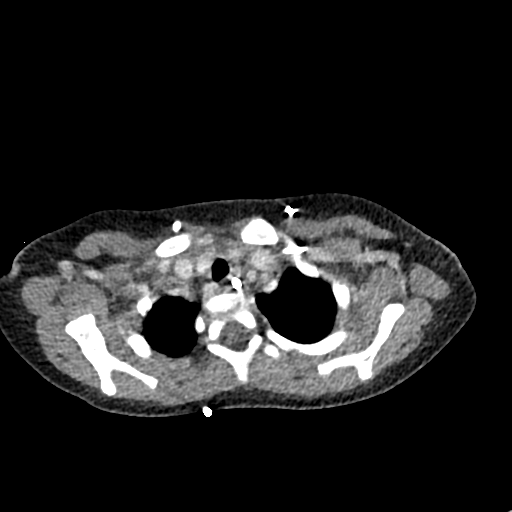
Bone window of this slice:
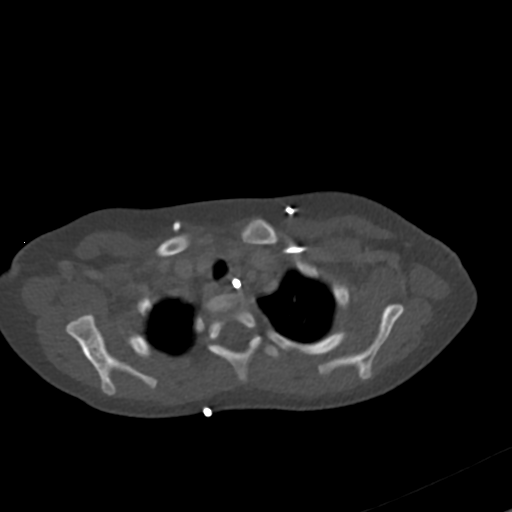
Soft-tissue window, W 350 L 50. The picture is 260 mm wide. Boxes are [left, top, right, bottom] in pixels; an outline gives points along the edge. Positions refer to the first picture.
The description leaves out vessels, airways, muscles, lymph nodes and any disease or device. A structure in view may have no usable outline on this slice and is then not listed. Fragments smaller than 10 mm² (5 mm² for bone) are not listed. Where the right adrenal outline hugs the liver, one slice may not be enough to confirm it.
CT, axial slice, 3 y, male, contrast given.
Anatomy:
- Vertebral canal: [218, 321, 251, 351]
- Right lung: outline 164,296 179,297 197,306 193,324 196,336 195,343 188,352 179,356 170,356 153,348 143,333 144,321 148,313 153,305
- Left lung: outline 290,269 296,270 307,278 323,282 333,296 335,309 331,327 315,341 303,343 279,333 258,306 258,298 274,292
- Esophagus: [224, 272, 249, 291]
- Bone: outline 90,313 94,318 95,326 103,337 108,353 139,372 154,378 157,381 155,387 150,387 141,379 126,371 113,368 109,376 115,386 115,392 109,395 102,390 101,380 97,371 84,355 77,341 65,330 66,326 72,320; [127, 334, 150, 357]; [137, 295, 151, 314]; [156, 235, 189, 257]; [196, 317, 204, 331]; outline 239,291 241,291 243,295 243,307 252,315 255,322 255,325 251,328 247,327 234,317 234,315 242,306 242,303 239,300 224,311 220,310 213,312 206,306 207,302 214,296 218,296 221,294 236,294; outline 255,335 258,335 261,338 261,341 246,364 247,369 245,380 241,380 238,377 238,374 230,362 225,358 210,351 208,348 208,345 210,344 217,344 234,352 244,352 249,347 249,343; [209, 320, 223, 339]; [242, 219, 276, 243]; [265, 345, 278, 357]; outline 270,330 291,342 301,345 315,344 333,333 339,331 343,331 345,333 345,337 335,348 323,354 317,355 304,353 296,348 281,348 269,338 268,332; [296, 262, 318, 276]; outline 389,304 400,304 403,306 404,310 394,322 388,336 376,352 372,360 371,375 366,379 362,379 358,375 358,370 354,365 335,367 328,373 321,374 318,370 318,366 320,364 335,358 362,352 371,345 378,333 383,309; [333, 282, 349, 307]
- Body surface (skin): outline 319,192 360,196 396,213 444,244 457,257 473,287 473,309 455,336 417,372 379,395 346,405 309,410 241,408 166,417 123,415 94,407 53,385 1,337 1,272 30,242 83,216 110,209 152,209 214,200 281,198